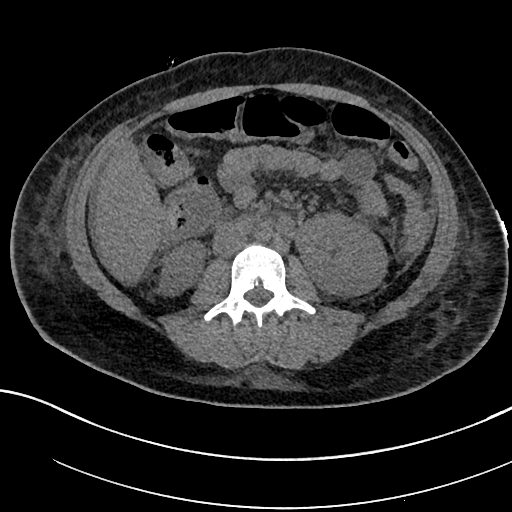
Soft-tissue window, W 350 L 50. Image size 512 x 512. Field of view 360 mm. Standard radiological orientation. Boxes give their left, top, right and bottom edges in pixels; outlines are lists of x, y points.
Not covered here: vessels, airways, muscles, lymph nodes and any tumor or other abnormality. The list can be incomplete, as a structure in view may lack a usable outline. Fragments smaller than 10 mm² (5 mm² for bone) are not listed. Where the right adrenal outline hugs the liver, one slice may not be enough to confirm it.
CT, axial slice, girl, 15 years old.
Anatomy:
Liver at outline (126, 141) (137, 148) (159, 197) (163, 217) (157, 247) (136, 283) (129, 287) (104, 265) (98, 252) (95, 229) (98, 192) (104, 169) (114, 151). The small bowel is at outline (259, 143) (304, 151) (322, 160) (337, 158) (352, 147) (367, 149) (378, 163) (373, 179) (388, 200) (390, 214) (383, 218) (363, 214) (344, 179) (331, 183) (290, 171) (253, 171) (250, 175) (256, 182) (257, 198) (246, 210) (238, 210) (230, 194) (218, 181) (217, 167) (229, 149); outline (290, 93) (306, 96) (320, 102) (326, 108) (328, 113) (328, 119) (326, 123) (315, 127) (306, 125) (289, 118) (281, 108) (279, 101) (281, 96). Large bowel: outline (153, 131) (164, 131) (170, 135) (188, 157) (195, 173) (209, 176) (222, 204) (221, 221) (211, 234) (191, 236) (180, 241) (166, 252) (157, 266) (154, 265) (154, 259) (164, 234) (164, 197) (170, 190) (155, 184) (137, 146) (145, 134); outline (260, 93) (277, 96) (279, 108) (288, 119) (311, 128) (314, 131) (311, 141) (304, 144) (290, 140) (257, 139) (235, 145) (204, 136) (183, 139) (160, 123) (166, 116) (186, 108) (235, 95) (250, 98); outline (338, 102) (346, 102) (366, 108) (388, 122) (392, 128) (389, 139) (400, 139) (408, 144) (419, 159) (419, 168) (416, 171) (412, 171) (393, 162) (386, 154) (387, 149) (379, 147) (376, 141) (348, 139) (337, 136) (330, 124) (330, 114) (334, 104); outline (386, 172) (407, 181) (421, 192) (424, 207) (429, 216) (429, 224) (422, 244) (408, 257) (402, 256) (399, 251) (399, 241) (405, 221) (404, 201) (400, 195) (390, 192) (386, 187) (383, 178) (383, 175). Right kidney: outline (190, 241) (202, 242) (207, 248) (207, 260) (200, 277) (193, 286) (179, 295) (166, 296) (160, 293) (157, 289) (158, 278) (164, 260) (176, 247). Left kidney: outline (325, 210) (335, 210) (366, 225) (381, 241) (388, 265) (383, 281) (374, 290) (357, 297) (337, 297) (320, 290) (310, 278) (295, 241) (295, 232) (308, 218). The bone is at outline (250, 246) (262, 246) (280, 256) (285, 270) (285, 288) (293, 297) (312, 307) (315, 310) (313, 313) (299, 307) (292, 307) (280, 315) (272, 309) (261, 314) (261, 325) (258, 325) (256, 315) (247, 310) (243, 311) (240, 320) (235, 323) (225, 311) (217, 313) (208, 320) (204, 318) (213, 307) (229, 295) (234, 260) (239, 253) with a hole (259, 275) (264, 280) (264, 287) (274, 293) (274, 296) (260, 308) (254, 307) (243, 298) (244, 292) (258, 283) (256, 278). Body surface (skin): outline (282, 46) (334, 54) (388, 78) (418, 100) (445, 127) (475, 167) (510, 237) (510, 288) (499, 320) (485, 344) (454, 371) (400, 397) (349, 407) (262, 409) (222, 407) (149, 393) (81, 363) (43, 339) (20, 300) (10, 264) (14, 210) (20, 191) (40, 157) (91, 108) (137, 80) (206, 54) (253, 52).